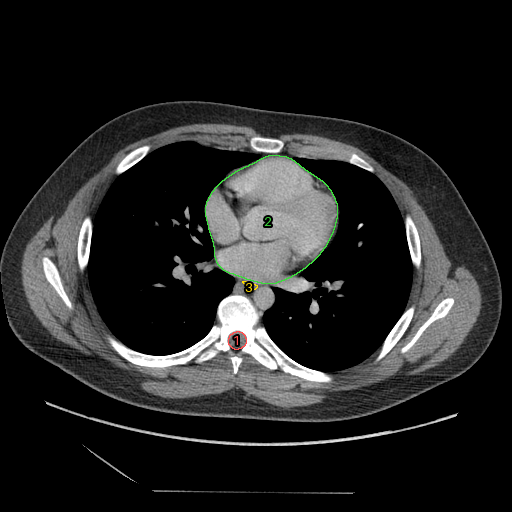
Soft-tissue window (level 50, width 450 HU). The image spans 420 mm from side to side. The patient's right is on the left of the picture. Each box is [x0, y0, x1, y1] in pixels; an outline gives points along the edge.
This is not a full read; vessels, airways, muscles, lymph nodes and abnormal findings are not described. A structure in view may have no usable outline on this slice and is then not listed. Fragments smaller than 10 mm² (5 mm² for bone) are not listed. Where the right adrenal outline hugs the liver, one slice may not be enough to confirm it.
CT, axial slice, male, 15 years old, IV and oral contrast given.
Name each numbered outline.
1: spinal canal
2: heart
3: esophagus
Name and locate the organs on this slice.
| Label | Position |
|---|---|
| Spinal canal | [228, 331, 246, 349] |
| Right lung | outline 177,142 194,142 205,148 246,152 256,157 227,171 212,187 203,204 213,254 211,258 193,265 203,274 214,269 228,274 233,279 231,290 217,304 209,330 198,341 174,353 154,355 129,347 106,324 92,295 88,262 94,220 115,180 155,150 with a hole 186,205 190,209 189,230 183,225 187,222 183,216 with a hole 171,217 179,221 181,224 179,226 172,227 with a hole 198,224 204,229 202,234 195,229 with a hole 190,234 195,235 203,245 196,244 189,236 with a hole 174,255 190,262 186,267 192,275 190,286 172,277 with a hole 158,282 167,286 155,288 152,284; 148.2 cm² |
| Left lung | outline 304,158 346,162 372,174 387,189 399,211 411,261 409,294 393,326 364,359 333,371 313,369 293,359 274,342 264,324 264,313 276,301 275,289 293,294 308,292 310,295 317,288 324,288 329,294 340,290 345,282 344,279 325,279 317,285 304,276 304,271 332,245 340,224 340,204 336,195 323,179 300,163 299,160 with a hole 361,221 364,224 357,230 355,227 with a hole 360,239 364,243 357,248 354,245 with a hole 336,293 342,293 345,296 337,298 with a hole 312,297 318,298 320,304 315,316 307,309; 119.0 cm² |
| Heart | outline 268,155 294,160 322,180 337,203 335,226 320,254 296,274 276,283 261,283 223,270 216,262 205,216 206,201 222,180; 86.2 cm² |
| Esophagus | [242, 281, 257, 291] |
| Bones | outline 44,258 47,258 55,267 63,291 71,305 70,306 66,304 46,277 44,271; [78, 218, 91, 267]; outline 235,295 243,296 253,307 257,315 252,326 253,330 262,328 286,356 305,368 322,373 329,379 307,380 285,371 277,362 276,367 271,369 242,350 247,338 239,330 232,331 228,335 229,349 225,351 221,349 210,358 199,360 207,350 220,341 218,336 184,363 159,368 133,363 119,353 111,343 114,340 133,352 147,356 176,354 202,340 214,327 220,328 222,322 218,314 219,306 224,299 with a hole 255,337 274,356 275,361 254,342; outline 145,146 147,147 147,152 139,160 128,168 122,171 118,171 118,166 129,154; [231, 356, 241, 373]; [252, 138, 282, 151]; [350, 154, 369, 168]; outline 411,308 413,309 413,313 408,326 395,344 383,356 379,358 384,347 386,338 401,317; outline 448,298 451,298 453,300 453,303 448,312 443,317 435,319 431,322 414,343 407,350 402,351 402,349 412,340 418,330 430,318 437,306 442,301; [406, 216, 420, 264] |
| Skin surface | outline 179,101 216,102 349,120 397,136 429,156 444,171 467,206 487,243 499,276 499,320 481,356 453,379 380,413 337,423 282,423 170,415 133,407 83,385 28,349 12,329 1,289 1,249 20,214 71,152 101,126 144,106 |